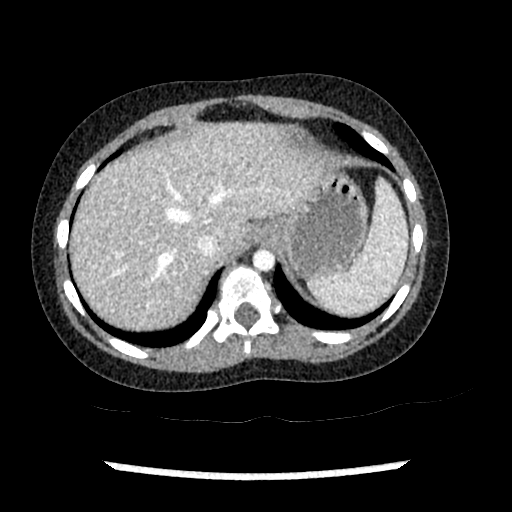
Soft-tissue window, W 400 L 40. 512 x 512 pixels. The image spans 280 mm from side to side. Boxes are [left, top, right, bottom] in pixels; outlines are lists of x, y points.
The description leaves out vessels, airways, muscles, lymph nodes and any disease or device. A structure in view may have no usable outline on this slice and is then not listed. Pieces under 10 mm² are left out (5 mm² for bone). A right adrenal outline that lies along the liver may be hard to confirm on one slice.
Pediatric CT, axial slice, 4-year-old male, IV contrast given.
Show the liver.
Outline 204,122 284,123 294,138 319,148 325,158 325,170 288,217 255,217 249,221 247,247 219,261 209,270 188,312 180,321 150,330 114,325 89,305 74,275 71,235 80,201 93,179 118,157 177,128.
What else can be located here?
- Right lung: outline 214,277 216,278 215,293 205,312 205,318 203,322 188,337 171,345 161,345 158,347 135,343 112,334 105,329 99,321 111,328 129,334 163,334 170,330 174,330 184,324 196,311
- Spinal canal: [235, 303, 258, 325]
- Esophagus: [255, 220, 282, 244]
- Left lung: outline 278,268 296,294 308,306 341,320 364,319 364,321 352,327 341,327 338,329 322,329 299,321 290,314 276,292 276,288 274,286 274,274; outline 337,125 344,125 349,127 374,150 383,155 387,163 384,164 381,161 378,161 361,153 339,133 336,128
- Stomach: outline 333,171 343,172 362,195 366,206 365,235 343,270 302,275 288,257 288,229 296,210 316,181
- Heart: [288, 123, 312, 141]
- Spleen: outline 379,176 391,187 405,218 405,262 397,283 382,303 365,313 341,315 323,305 311,292 306,280 311,275 343,273 359,256 372,224 375,181
- Bones: [57, 220, 68, 247]; [64, 280, 83, 314]; [76, 164, 95, 188]; outline 114,338 136,347 145,352 147,355 144,358 137,358 121,352 116,349 109,341; outline 209,310 214,311 216,313 218,318 217,321 197,344 190,348 186,347 186,344 189,340 206,321; outline 240,267 248,268 259,276 270,299 269,311 278,330 275,333 260,332 255,335 232,332 223,341 219,342 213,335 222,320 218,305 222,299 222,287 230,273 with a hole 243,301 250,302 260,312 260,318 248,332 233,317 235,308; [244, 341, 250, 353]; [276, 305, 281, 313]; [313, 332, 350, 344]; [363, 132, 387, 153]; outline 404,285 406,285 409,288 406,296 396,310 390,316 383,320 382,318 389,308 398,290; [403, 179, 416, 201]; [412, 224, 423, 251]
- Skin surface: outline 296,73 337,76 377,93 410,127 435,171 447,213 449,253 441,296 422,334 403,354 383,367 337,381 268,379 199,391 150,391 116,383 88,368 70,352 50,324 38,297 32,271 31,240 36,206 48,170 62,144 96,109 140,88 184,80 241,80